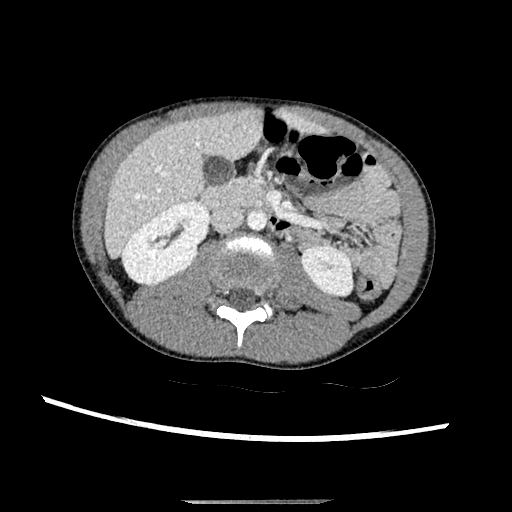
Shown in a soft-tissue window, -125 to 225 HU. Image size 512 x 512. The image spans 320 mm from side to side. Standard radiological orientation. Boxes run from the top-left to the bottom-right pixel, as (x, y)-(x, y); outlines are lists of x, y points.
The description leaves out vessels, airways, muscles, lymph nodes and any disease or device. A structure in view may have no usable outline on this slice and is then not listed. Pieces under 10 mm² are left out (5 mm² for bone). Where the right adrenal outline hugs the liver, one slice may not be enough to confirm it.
CT, axial slice, boy, 10 years old, with intravenous contrast.
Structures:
[{"structure": "vertebral canal", "location": ["(229, 288)-(254, 310)"]},
{"structure": "liver", "location": ["outline (251, 107) (262, 110) (261, 136) (251, 150) (239, 158) (217, 152) (204, 153) (199, 159) (201, 192) (173, 203) (141, 222) (127, 236) (119, 255) (112, 259) (105, 248) (104, 220) (112, 178) (123, 157) (150, 134) (170, 123)", "outline (281, 110) (288, 110) (316, 122) (326, 127) (328, 131) (311, 132) (291, 127) (281, 117) (277, 115) (278, 112)"], "area": "area 42.9 cm²"},
{"structure": "gallbladder", "location": ["(201, 154)-(235, 186)"], "area": "area 3.7 cm²"},
{"structure": "duodenum", "location": ["outline (238, 178) (247, 178) (256, 181) (261, 186) (275, 214) (282, 220) (296, 226) (295, 232) (289, 238) (278, 239) (273, 236) (267, 227) (268, 215) (259, 207) (222, 205) (210, 209) (200, 199) (200, 196) (206, 188) (220, 188)"], "area": "area 8.3 cm²"},
{"structure": "small bowel", "location": ["outline (281, 147) (289, 148) (296, 155) (307, 184) (317, 189) (333, 185) (342, 164) (353, 154) (359, 154) (368, 169) (380, 166) (386, 172) (391, 181) (390, 187) (401, 204) (397, 219) (402, 225) (395, 274) (387, 289) (383, 290) (376, 274) (357, 273) (349, 255) (338, 247) (313, 244) (299, 251) (292, 238) (300, 226) (346, 243) (351, 248) (370, 247) (376, 241) (368, 224) (349, 221) (338, 229) (313, 215) (290, 192) (270, 181) (261, 167) (269, 154)"], "area": "area 35.3 cm²"},
{"structure": "large bowel", "location": ["outline (266, 106) (272, 107) (275, 115) (289, 128) (311, 134) (340, 133) (348, 136) (375, 156) (378, 161) (377, 166) (370, 169) (364, 163) (362, 156) (354, 152) (343, 161) (332, 184) (326, 187) (310, 185) (307, 182) (305, 168) (296, 153) (286, 145) (274, 145) (264, 139) (263, 117)", "(355, 274)-(381, 301)"], "area": "area 16.8 cm²"},
{"structure": "right kidney", "location": ["outline (189, 200) (200, 202) (209, 213) (208, 230) (197, 245) (193, 261) (163, 281) (153, 284) (134, 281) (127, 274) (121, 260) (122, 250) (129, 237) (154, 216)"], "area": "area 19.5 cm²"},
{"structure": "left kidney", "location": ["(301, 245)-(353, 296)"], "area": "area 8.0 cm²"},
{"structure": "bone", "location": ["outline (221, 306) (227, 306) (238, 312) (246, 312) (256, 308) (263, 308) (267, 306) (271, 312) (262, 321) (256, 320) (248, 325) (244, 330) (241, 337) (241, 341) (239, 343) (237, 328) (228, 319) (221, 317) (217, 313) (218, 308)", "outline (243, 237) (257, 238) (262, 240) (268, 245) (271, 250) (270, 252) (267, 254) (261, 251) (255, 251) (244, 247) (229, 247) (228, 244) (230, 242)"]},
{"structure": "body surface (skin)", "location": ["outline (204, 96) (257, 96) (327, 106) (380, 134) (409, 161) (431, 202) (435, 246) (427, 282) (417, 300) (400, 319) (354, 351) (324, 365) (305, 369) (179, 359) (146, 345) (118, 322) (90, 283) (74, 244) (72, 216) (82, 172) (97, 148) (126, 122) (157, 108)"]}]